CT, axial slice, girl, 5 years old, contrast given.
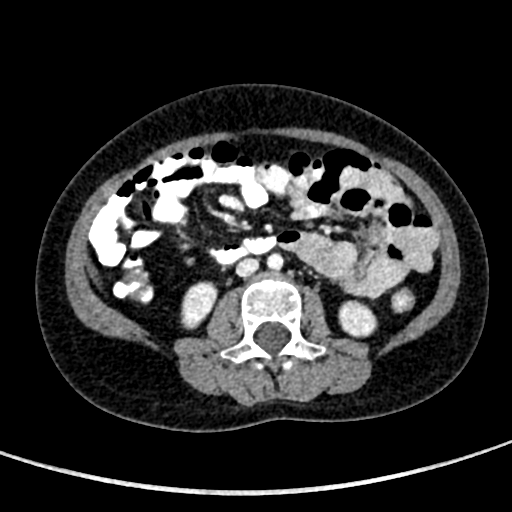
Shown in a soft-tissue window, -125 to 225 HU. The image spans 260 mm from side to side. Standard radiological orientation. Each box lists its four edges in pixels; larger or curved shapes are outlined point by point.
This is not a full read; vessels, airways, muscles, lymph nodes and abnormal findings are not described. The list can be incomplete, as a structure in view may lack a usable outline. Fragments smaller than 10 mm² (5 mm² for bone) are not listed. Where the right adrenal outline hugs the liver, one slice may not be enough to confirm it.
Anatomy:
[{"structure": "liver", "location": ["left=82, top=254, right=103, bottom=292"]},
{"structure": "small intestine", "location": ["outline (221, 138) (232, 140) (257, 160) (270, 160) (282, 165) (286, 164) (287, 153) (293, 149) (304, 149) (312, 157) (317, 157) (331, 147) (339, 146) (358, 150) (373, 158) (413, 198) (415, 210) (428, 214) (437, 227) (440, 241) (432, 254) (433, 267) (423, 273) (411, 269) (401, 282) (371, 298) (343, 291) (293, 252) (278, 246) (258, 255) (244, 255) (231, 263) (219, 264) (207, 253) (210, 246) (218, 248) (224, 243) (240, 242) (245, 237) (272, 236) (288, 229) (353, 242) (367, 227) (369, 216) (344, 215) (342, 221) (317, 216) (295, 221) (290, 217) (293, 208) (288, 199) (269, 191) (263, 206) (257, 209) (246, 206) (240, 212) (218, 202) (222, 194) (242, 197) (236, 183) (201, 183) (180, 202) (189, 209) (178, 222) (159, 221) (154, 218) (153, 208) (160, 199) (161, 191) (159, 180) (154, 176) (145, 181) (144, 188) (132, 195) (123, 210) (137, 222) (136, 230) (163, 232) (143, 247) (126, 249) (117, 264) (101, 263) (89, 230) (100, 209) (124, 179) (149, 162)"]},
{"structure": "large intestine", "location": ["left=112, top=252, right=153, bottom=304", "left=140, top=197, right=153, bottom=224", "left=147, top=178, right=160, bottom=201", "left=390, top=286, right=414, bottom=313"]},
{"structure": "right kidney", "location": ["left=180, top=280, right=217, bottom=329"]},
{"structure": "left kidney", "location": ["left=339, top=302, right=375, bottom=336"]},
{"structure": "bones", "location": ["outline (264, 280) (285, 282) (296, 289) (300, 302) (299, 333) (304, 340) (323, 345) (325, 347) (323, 353) (310, 359) (293, 354) (281, 354) (290, 341) (292, 333) (280, 321) (267, 320) (256, 327) (252, 339) (269, 356) (268, 358) (255, 356) (235, 362) (220, 356) (222, 350) (232, 344) (239, 344) (243, 340) (245, 335) (242, 318) (244, 292) (251, 285)"]},
{"structure": "skin surface", "location": ["outline (232, 83) (297, 86) (359, 106) (421, 145) (462, 192) (477, 220) (485, 245) (489, 274) (487, 310) (471, 357) (459, 374) (433, 396) (407, 409) (363, 420) (281, 420) (220, 432) (180, 432) (128, 421) (96, 407) (76, 392) (56, 367) (38, 321) (35, 276) (42, 234) (60, 194) (101, 146) (135, 120) (187, 94)"]}]